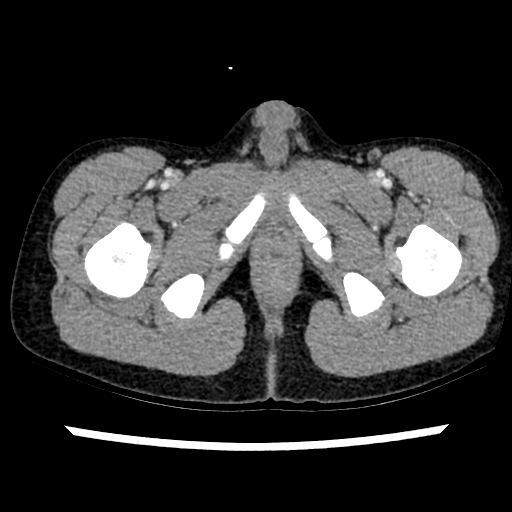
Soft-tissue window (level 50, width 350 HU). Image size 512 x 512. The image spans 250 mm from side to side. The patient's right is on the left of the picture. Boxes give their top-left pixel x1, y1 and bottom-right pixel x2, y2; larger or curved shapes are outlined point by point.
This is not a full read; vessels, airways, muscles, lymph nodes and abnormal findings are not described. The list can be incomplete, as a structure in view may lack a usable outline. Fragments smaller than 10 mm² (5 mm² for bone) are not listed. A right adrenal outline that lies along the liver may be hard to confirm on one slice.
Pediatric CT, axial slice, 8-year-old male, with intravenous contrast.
Structures:
Rectum at outline [269, 259, 279, 259, 285, 264, 286, 278, 283, 284, 269, 285, 264, 280, 263, 264, 266, 260]. Right proximal femur: outline [123, 222, 133, 224, 142, 238, 152, 245, 145, 283, 140, 291, 128, 298, 115, 297, 100, 291, 88, 279, 84, 268, 87, 251]. The left proximal femur is at outline [420, 223, 427, 224, 451, 241, 462, 256, 461, 268, 455, 280, 445, 290, 433, 296, 420, 296, 410, 290, 402, 279, 401, 265, 395, 252, 405, 243, 411, 229]. The other bones are at outline [192, 273, 197, 274, 201, 277, 204, 282, 204, 288, 194, 313, 188, 318, 182, 318, 171, 312, 166, 307, 161, 297, 173, 283]; x1=220 y1=243 x2=233 y2=258; outline [258, 194, 263, 198, 265, 202, 261, 213, 252, 226, 252, 228, 239, 243, 234, 243, 230, 241, 226, 235, 226, 229]; outline [293, 195, 303, 207, 325, 228, 326, 233, 324, 236, 330, 241, 331, 255, 329, 258, 326, 259, 317, 253, 313, 248, 313, 243, 306, 237, 292, 215, 289, 208, 289, 200]; outline [350, 272, 354, 272, 363, 276, 371, 282, 384, 297, 381, 304, 376, 309, 361, 316, 357, 316, 352, 313, 345, 292, 343, 279, 344, 276]. Skin surface at outline [269, 101, 282, 101, 301, 108, 330, 135, 343, 142, 396, 137, 436, 138, 465, 148, 487, 165, 496, 177, 510, 211, 511, 240, 510, 301, 489, 350, 456, 373, 395, 395, 336, 404, 270, 402, 244, 405, 174, 401, 127, 391, 51, 363, 29, 351, 18, 339, 12, 325, 12, 281, 32, 208, 57, 165, 79, 147, 106, 138, 141, 137, 186, 145, 207, 144, 221, 136, 247, 111].